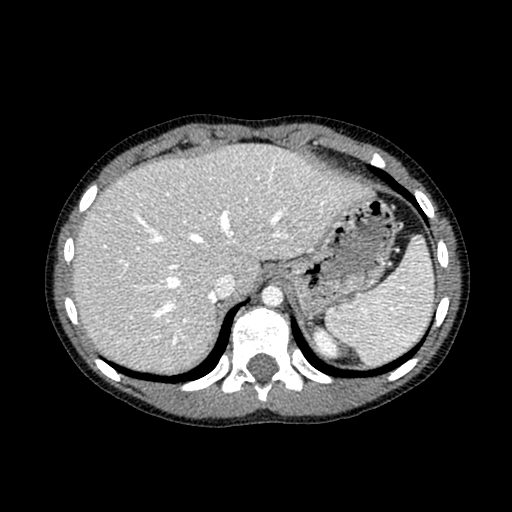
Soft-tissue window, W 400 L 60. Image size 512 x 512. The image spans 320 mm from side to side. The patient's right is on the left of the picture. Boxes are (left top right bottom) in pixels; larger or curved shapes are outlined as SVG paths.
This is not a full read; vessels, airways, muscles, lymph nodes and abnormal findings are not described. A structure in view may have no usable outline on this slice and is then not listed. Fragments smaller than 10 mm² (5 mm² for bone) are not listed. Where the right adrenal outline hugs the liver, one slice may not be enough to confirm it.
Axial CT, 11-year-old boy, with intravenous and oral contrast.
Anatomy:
- Spinal canal: outline M263 354L269 356L274 361L277 368L268 379L262 381L249 370L248 366L253 358Z
- Right lung: outline M230 311H233V315L231 318V324L229 326L227 342L217 362L211 369L203 375L195 378H190L188 374L197 368L212 353L220 336V332L224 324V321Z
- Left lung: outline M294 325L296 326L303 341L311 353L319 361L328 367L336 370L352 373L335 375L327 373L315 367L307 359L301 347L298 344L294 334Z; outline M378 172H381L388 176L398 184L410 197L408 198L403 193L396 190L384 177L378 174Z; (383 358 402 369)
- Esophagus: outline M266 261L280 262L285 267L286 276L275 275L265 281L262 277L260 266L262 262Z
- Liver: outline M239 143L279 146L320 170L355 180L376 194L361 197L336 213L314 244L299 255L289 259H261L253 289L243 298L231 296L217 303L215 328L209 346L190 366L174 373L160 374L140 371L111 360L94 345L86 331L74 285L76 246L90 209L107 187L138 166L172 158L192 159L219 147Z
- Spleen: outline M417 233L425 240L434 278L429 319L418 337L401 353L381 363L367 365L351 345L330 331L325 323L326 315L333 305L382 283L398 267Z
- Stomach: outline M370 198L385 203L396 224L395 241L379 281L368 289L341 297L322 315L307 317L300 310L292 291V268L314 251L345 211Z
- Left kidney: outline M317 328L324 331L334 342L340 351L338 356L327 355L317 346L313 338Z
- Bones: (64 238 74 261); (65 298 77 323); outline M92 186H95L97 189L95 197L89 206L81 211L79 207L80 201L84 194Z; (95 360 119 380); outline M224 355L227 357L228 360V368L227 371L220 378L201 389L185 390L182 388L184 385L198 380L210 373L217 366Z; outline M261 307L279 314L286 322L288 328L286 351L292 369L301 380V389H289L282 380H273L272 377L279 370L278 363L273 356L259 352L253 355L246 364V369L254 380L252 382L245 380L238 390L225 392L222 387L233 367L234 326L240 317Z; (255 385 271 400); outline M296 349L313 368L324 374L331 380L327 383H322L314 381L304 375L292 363V355L294 350Z; (371 153 384 167); outline M412 359L417 360L410 370L393 380L388 378L399 367Z; outline M416 191L421 192L429 200L433 208L432 217L427 215L421 207L415 195Z; (436 297 448 325); (437 241 448 267)
- Skin surface: outline M192 114L246 119L295 114L332 118L386 138L423 169L455 216L469 264V294L463 319L447 354L430 375L391 401L345 419L314 424L198 427L140 411L100 388L79 369L52 324L44 290L46 256L58 216L78 182L112 147L140 130Z